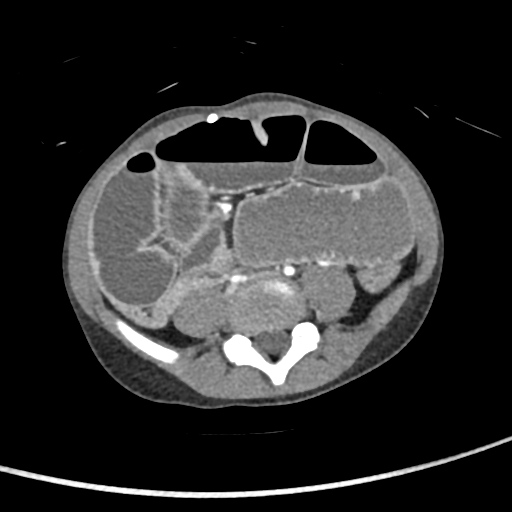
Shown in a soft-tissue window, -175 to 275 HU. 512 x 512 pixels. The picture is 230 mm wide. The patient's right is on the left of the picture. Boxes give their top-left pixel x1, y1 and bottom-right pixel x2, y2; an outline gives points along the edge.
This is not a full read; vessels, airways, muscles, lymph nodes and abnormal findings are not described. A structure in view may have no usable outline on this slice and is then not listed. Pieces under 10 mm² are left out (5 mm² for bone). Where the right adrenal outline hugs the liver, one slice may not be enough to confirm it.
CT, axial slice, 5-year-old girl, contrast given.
Structures:
Small bowel: outline [273, 113, 298, 113, 309, 119, 335, 120, 381, 154, 387, 170, 402, 185, 414, 215, 415, 231, 409, 250, 396, 259, 371, 265, 330, 258, 260, 267, 243, 265, 235, 255, 232, 237, 237, 204, 285, 184, 216, 193, 208, 198, 207, 204, 220, 211, 225, 243, 209, 271, 177, 276, 154, 302, 146, 306, 120, 304, 107, 298, 92, 270, 87, 232, 93, 204, 115, 169, 130, 155, 202, 118, 220, 114, 258, 117]. The large bowel is at outline [182, 277, 217, 277, 223, 278, 223, 281, 209, 287, 193, 287, 187, 290, 172, 310, 165, 324, 159, 327, 146, 327, 140, 325, 123, 315, 115, 307, 124, 306, 137, 308, 150, 316, 156, 304, 171, 286]; x1=215 y1=250 x2=233 y2=273; x1=356 y1=264 x2=400 y2=291. The bone is at outline [118, 321, 124, 323, 134, 331, 152, 342, 174, 351, 178, 355, 177, 357, 170, 363, 157, 359, 146, 353, 126, 338, 118, 328]; outline [303, 322, 309, 322, 315, 326, 319, 335, 317, 346, 304, 354, 287, 371, 283, 382, 278, 385, 264, 371, 257, 367, 246, 364, 237, 365, 227, 357, 224, 351, 224, 343, 234, 335, 239, 334, 245, 336, 251, 342, 251, 346, 268, 363, 276, 364, 291, 346, 292, 330, 296, 325]. Body surface (skin): outline [259, 93, 292, 96, 355, 120, 385, 137, 412, 162, 434, 197, 442, 225, 443, 261, 433, 301, 415, 334, 396, 354, 369, 372, 320, 395, 284, 405, 257, 407, 199, 408, 152, 401, 133, 393, 108, 373, 90, 347, 73, 310, 62, 268, 64, 235, 71, 210, 98, 167, 150, 119, 176, 108, 224, 106].